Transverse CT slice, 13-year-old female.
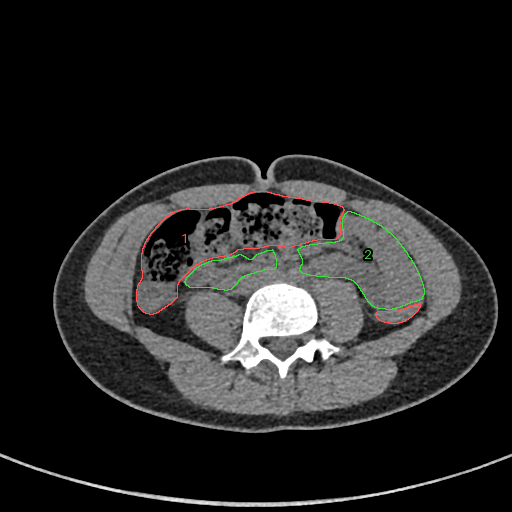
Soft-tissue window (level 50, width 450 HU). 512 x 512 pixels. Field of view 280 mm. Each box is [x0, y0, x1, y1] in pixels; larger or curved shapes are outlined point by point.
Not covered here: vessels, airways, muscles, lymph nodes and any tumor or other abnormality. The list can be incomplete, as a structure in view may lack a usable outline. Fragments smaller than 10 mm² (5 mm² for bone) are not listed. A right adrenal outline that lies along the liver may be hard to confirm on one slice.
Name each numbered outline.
1: large intestine
2: small intestine
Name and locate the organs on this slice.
- Large intestine: outline 254,191 340,205 344,209 339,222 341,233 336,239 318,239 291,247 244,248 204,260 179,281 177,297 170,304 153,314 143,312 136,301 136,289 142,277 141,253 155,227 174,211 214,208; outline 418,303 420,304 418,310 411,317 402,322 384,322 379,320 375,315 377,311 396,311
- Small intestine: outline 272,249 276,258 276,267 274,269 265,269 245,275 231,289 189,287 184,282 186,277 196,267 208,261 220,260 238,254 251,259 258,253; outline 347,211 376,222 397,239 419,273 424,288 421,299 392,309 377,308 367,301 350,279 309,275 299,270 302,259 297,249 340,240 343,236 342,218
- Bones: outline 273,284 287,284 304,290 315,305 317,319 312,327 299,334 259,337 258,343 262,347 282,362 311,340 325,340 338,348 326,358 319,348 313,352 311,361 297,357 288,366 284,377 280,376 278,367 266,358 249,368 238,359 222,359 240,342 244,315 252,295 260,288
- Skin surface: outline 298,154 338,162 381,182 443,220 475,249 495,287 497,321 487,348 473,367 441,393 390,415 335,428 262,433 212,429 165,419 126,405 97,387 68,353 56,325 53,305 58,271 83,230 123,194 176,166 220,156 240,157 265,165 284,156